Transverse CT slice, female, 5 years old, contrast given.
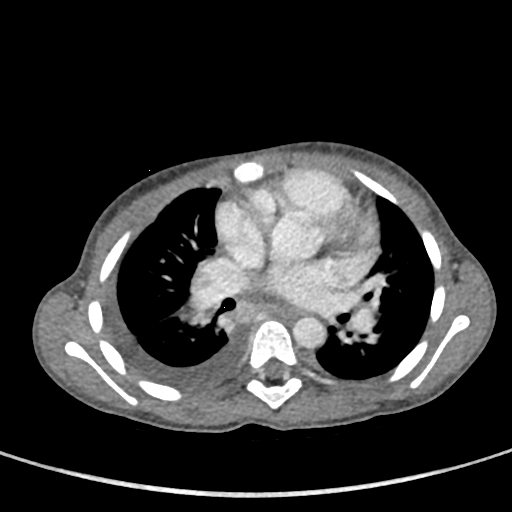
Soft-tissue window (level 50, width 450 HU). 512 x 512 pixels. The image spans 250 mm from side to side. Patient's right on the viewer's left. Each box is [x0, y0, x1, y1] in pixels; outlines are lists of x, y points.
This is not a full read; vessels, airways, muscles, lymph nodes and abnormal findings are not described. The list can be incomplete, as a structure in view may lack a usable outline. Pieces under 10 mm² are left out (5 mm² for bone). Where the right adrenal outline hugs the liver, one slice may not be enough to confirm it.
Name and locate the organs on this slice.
Vertebral canal: [265, 361, 283, 377]. The right lung is at outline 199,188 219,192 213,208 215,243 208,247 199,245 198,213 193,219 193,236 183,232 181,235 195,252 201,250 202,257 194,263 185,299 163,319 176,318 182,326 194,328 201,335 212,332 217,337 223,334 226,340 202,361 192,365 170,365 151,355 128,326 118,300 118,278 124,258 140,235 178,197. Left lung: outline 381,199 404,214 425,249 433,273 429,312 415,344 392,367 368,377 340,377 320,362 318,353 331,336 337,339 341,348 359,346 360,356 367,355 363,345 380,343 384,330 376,331 375,328 382,316 382,292 392,286 388,280 399,271 397,265 390,270 378,265 384,253 378,210. Heart: outline 297,167 323,170 337,176 363,193 376,213 378,255 359,281 358,295 352,307 330,317 250,283 221,246 216,229 216,211 225,198. Esophagus at [270, 304, 294, 322]. Bone at outline 71,341 78,344 118,387 129,396 134,398 137,402 135,404 128,402 108,384 89,363 81,358 71,356 68,354 65,350 65,345; [88, 301, 102, 332]; outline 128,232 129,234 127,240 118,258 107,276 101,281 100,272 107,255 115,244; outline 101,340 107,342 120,355 123,362 125,373 120,373 108,362 100,348; outline 141,381 147,381 155,384 168,386 176,390 180,396 175,400 163,400 158,397 155,397 142,388 139,384; [235, 162, 263, 181]; outline 292,378 298,379 301,382 301,385 293,394 275,408 271,407 247,388 247,385 252,380 256,380 260,382 264,387 269,388 273,386 281,387; [250, 321, 295, 368]; outline 354,172 359,172 363,174 386,189 395,198 395,202 380,195 368,187 358,178; outline 422,342 425,342 427,345 423,355 418,362 403,376 398,379 391,380 400,363; outline 459,315 464,315 468,318 468,325 465,328 456,332 450,338 424,378 417,386 411,387 410,384 421,374 430,362 436,350 448,332 452,322; [422, 232, 440, 268]; [431, 287, 444, 321]. Body surface (skin) at outline 306,141 357,146 402,167 428,192 454,233 485,271 495,298 493,328 480,354 452,385 415,408 358,423 291,431 249,426 226,432 197,433 163,429 99,411 69,394 47,374 33,343 36,311 45,295 73,270 94,224 115,198 147,176 183,162.